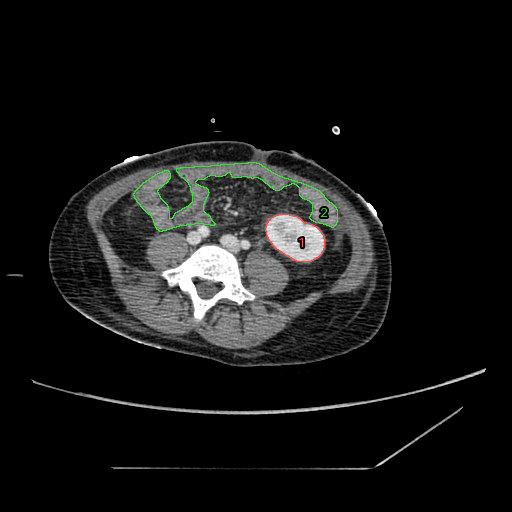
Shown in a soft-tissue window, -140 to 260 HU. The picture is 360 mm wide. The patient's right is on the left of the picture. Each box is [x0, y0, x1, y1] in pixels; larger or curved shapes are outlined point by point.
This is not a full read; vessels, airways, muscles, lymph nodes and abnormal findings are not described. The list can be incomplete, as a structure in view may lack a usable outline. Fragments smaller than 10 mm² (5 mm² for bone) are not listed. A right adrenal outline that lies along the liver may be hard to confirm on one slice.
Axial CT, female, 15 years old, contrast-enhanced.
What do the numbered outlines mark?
1: left kidney
2: small intestine
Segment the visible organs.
Small intestine: outline 248,162 259,163 280,176 319,190 336,207 336,224 331,227 311,220 309,216 312,204 299,195 299,188 293,183 275,190 257,177 232,177 229,172 222,176 210,175 195,182 208,189 203,210 214,225 195,223 159,231 151,216 133,195 143,182 168,170 170,178 157,191 167,204 171,218 175,212 192,201 190,187 176,168
Left kidney: outline 278,214 297,216 305,223 316,226 324,237 324,248 321,254 311,261 296,261 276,249 269,241 265,227 268,220
Bones: outline 203,246 217,246 229,252 237,263 242,286 254,297 245,299 241,303 227,297 220,298 198,319 194,316 191,295 183,290 178,283 171,285 162,274 166,270 179,266 with a hole 195,275 220,280 225,287 211,299 203,300 197,295 191,281 191,278
Skin surface: outline 213,140 230,140 264,150 301,154 333,174 373,208 389,248 391,285 383,321 368,341 315,363 244,367 134,341 92,321 63,298 50,270 48,251 58,216 72,196 129,158